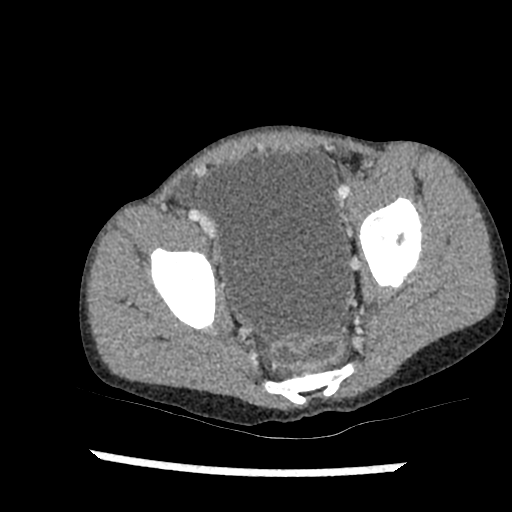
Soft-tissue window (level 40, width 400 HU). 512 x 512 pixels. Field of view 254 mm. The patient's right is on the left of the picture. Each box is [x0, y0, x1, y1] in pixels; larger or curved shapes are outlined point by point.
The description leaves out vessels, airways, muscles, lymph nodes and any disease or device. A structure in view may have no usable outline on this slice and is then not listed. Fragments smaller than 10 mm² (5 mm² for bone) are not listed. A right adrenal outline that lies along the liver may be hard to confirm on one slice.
Axial CT image, boy aged 9, with intravenous contrast.
On this slice:
The small bowel is at [171, 173, 196, 208]. Large bowel: [268, 330, 348, 370]; [334, 151, 353, 178]. Bladder: outline 275,148 315,148 332,160 354,280 353,301 336,326 319,333 281,339 256,335 233,313 222,282 214,222 194,198 198,181 211,168 253,152. Bone: outline 158,248 170,252 197,252 202,254 209,263 215,290 214,318 209,325 195,328 183,322 165,302 151,274 151,254; outline 348,364 351,365 353,371 339,383 337,389 332,394 324,394 324,391 327,388 326,385 306,391 299,391 297,393 305,399 305,401 300,404 291,401 280,393 272,393 268,391 265,386 267,382 281,383 286,380 301,378 306,375 340,370; outline 400,197 409,200 417,213 421,225 420,251 415,266 398,286 382,286 376,281 365,258 359,237 360,229 370,214. The body surface (skin) is at outline 272,125 310,127 368,140 417,142 453,159 482,197 510,260 510,300 497,330 485,343 453,365 363,407 284,423 227,423 149,401 109,385 95,373 88,361 79,320 82,274 98,233 119,209 152,191 202,148 239,131.